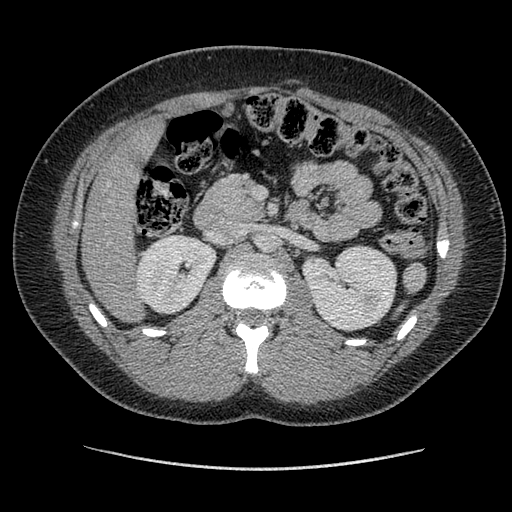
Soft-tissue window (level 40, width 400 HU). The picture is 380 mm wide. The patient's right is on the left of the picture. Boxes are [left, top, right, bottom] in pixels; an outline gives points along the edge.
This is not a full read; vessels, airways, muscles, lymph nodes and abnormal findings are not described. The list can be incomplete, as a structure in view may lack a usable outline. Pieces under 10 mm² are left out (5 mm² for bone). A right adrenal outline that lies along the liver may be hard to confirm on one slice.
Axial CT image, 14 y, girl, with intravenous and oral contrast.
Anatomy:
| Structure | Location |
|---|---|
| Liver | outline 158,121 163,122 163,132 143,167 132,208 135,287 143,316 137,323 127,323 105,308 84,273 81,248 87,198 94,175 108,154 134,130; about 49.2 cm² on this slice |
| Large intestine | outline 199,109 218,110 236,123 240,133 237,152 225,165 204,165 194,174 181,174 179,177 188,195 188,205 179,224 163,235 141,233 136,226 134,206 142,169 147,163 170,163 170,151 165,143 168,121 179,114; outline 259,93 300,98 347,123 367,128 396,146 417,171 425,194 428,219 419,231 424,243 423,254 418,258 401,257 381,246 381,238 385,234 402,228 394,207 394,196 382,188 373,174 377,157 375,151 356,157 332,151 326,157 320,157 310,153 303,143 290,145 273,133 257,129 248,121 245,103 249,97; about 89.6 cm² on this slice |
| Right kidney | outline 171,236 197,239 210,246 217,256 198,292 186,306 173,313 159,313 145,306 139,298 137,267 150,245; about 25.6 cm² on this slice |
| Duodenum | outline 228,175 239,175 243,179 245,184 245,193 237,202 216,215 209,223 203,226 198,226 193,221 192,214 203,194 213,181; about 8.8 cm² on this slice |
| Pancreas | outline 245,195 256,200 263,207 264,214 260,218 248,222 235,222 225,219 223,216 223,212 232,203; about 4.5 cm² on this slice |
| Spinal canal | outline 250,309 256,309 262,314 263,320 260,324 256,326 249,326 246,324 244,316 246,312 |
| Small intestine | outline 310,160 345,160 368,177 375,190 371,199 377,201 381,208 380,222 368,231 362,230 350,241 329,243 316,237 301,223 284,221 289,203 299,199 290,183 289,174 297,165; about 33.5 cm² on this slice |
| Left kidney | outline 355,245 374,248 390,260 395,271 395,292 387,313 378,322 358,330 342,330 328,324 317,311 302,266 307,258 318,256 334,265 345,250; about 32.9 cm² on this slice |
| Skeleton | [89, 304, 106, 326]; [143, 328, 164, 336]; outline 232,271 238,271 239,272 238,276 240,278 249,274 252,276 264,277 263,278 265,280 266,279 272,282 274,281 273,278 274,277 272,275 273,271 274,271 273,272 275,274 278,274 284,281 286,287 285,288 286,290 285,293 286,294 284,298 284,301 278,306 272,307 265,310 260,308 256,308 255,307 233,308 224,300 224,297 222,294 224,281 228,274; outline 240,323 246,325 250,329 255,329 264,325 267,327 268,330 268,334 258,347 256,357 258,370 255,373 249,372 245,368 247,359 245,342 236,332 236,328; [346, 339, 365, 345]; outline 412,316 415,316 416,318 415,323 403,337 398,339 397,336 402,326; [437, 240, 448, 257] |
| Outer skin contour | outline 232,45 324,50 382,66 419,87 446,110 467,135 489,173 505,228 505,266 495,307 483,327 458,353 410,395 385,411 345,423 304,427 263,419 198,425 136,413 112,402 89,385 46,340 22,302 12,262 16,210 28,172 56,127 96,90 145,62 183,50 |